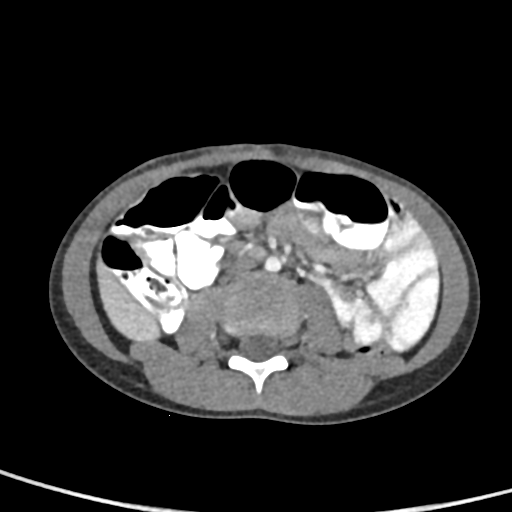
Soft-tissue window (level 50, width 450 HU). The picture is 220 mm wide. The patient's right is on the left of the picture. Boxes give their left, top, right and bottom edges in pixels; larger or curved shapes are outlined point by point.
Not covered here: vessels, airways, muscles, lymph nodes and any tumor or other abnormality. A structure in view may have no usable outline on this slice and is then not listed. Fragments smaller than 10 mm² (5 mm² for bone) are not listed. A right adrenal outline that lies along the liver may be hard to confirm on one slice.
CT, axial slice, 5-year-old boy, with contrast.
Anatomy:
The liver is at outline (97, 260) (153, 318) (158, 328) (156, 339) (151, 341) (136, 341) (120, 332) (111, 322) (100, 295) (96, 271). Large bowel at outline (106, 232) (121, 237) (170, 237) (174, 240) (175, 274) (189, 294) (187, 313) (175, 331) (165, 334) (151, 312) (105, 266) (98, 247); outline (346, 332) (350, 334) (351, 340) (355, 345) (380, 344) (387, 347) (391, 352) (387, 355) (365, 358) (361, 358) (350, 354) (346, 352) (344, 349) (344, 334). The small bowel is at outline (247, 157) (282, 160) (296, 172) (309, 168) (365, 176) (414, 214) (432, 244) (438, 265) (439, 287) (433, 321) (413, 349) (400, 353) (383, 342) (355, 343) (352, 334) (341, 328) (323, 287) (307, 277) (309, 273) (331, 275) (331, 269) (324, 263) (311, 261) (296, 243) (271, 235) (264, 226) (236, 238) (246, 241) (243, 247) (223, 273) (200, 291) (190, 290) (179, 278) (177, 243) (172, 235) (128, 236) (110, 230) (110, 225) (121, 211) (159, 180) (186, 172) (216, 172) (225, 177) (234, 161). The pancreas is at left=250, top=246, right=265, bottom=258. Bone: outline (233, 355) (243, 357) (252, 362) (264, 362) (274, 356) (281, 355) (285, 358) (287, 366) (284, 369) (274, 370) (269, 373) (262, 383) (261, 390) (258, 392) (256, 390) (254, 380) (248, 374) (241, 370) (231, 368) (229, 366) (228, 362). Body surface (skin) at outline (229, 144) (282, 144) (339, 154) (407, 180) (447, 213) (463, 236) (475, 265) (479, 312) (465, 354) (443, 381) (424, 395) (393, 410) (354, 421) (314, 425) (265, 419) (204, 418) (167, 411) (122, 393) (80, 362) (56, 326) (49, 298) (54, 257) (73, 221) (109, 184) (149, 160) (193, 148).